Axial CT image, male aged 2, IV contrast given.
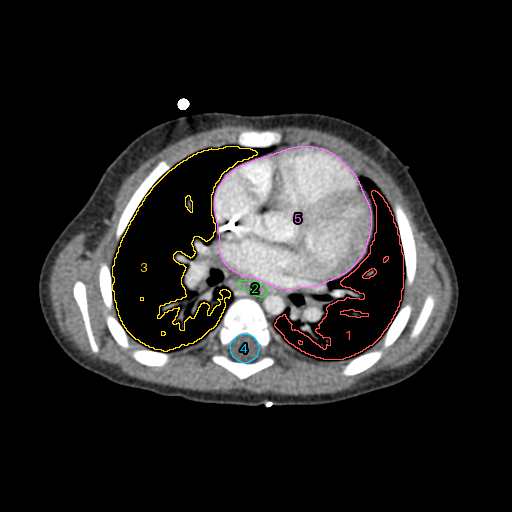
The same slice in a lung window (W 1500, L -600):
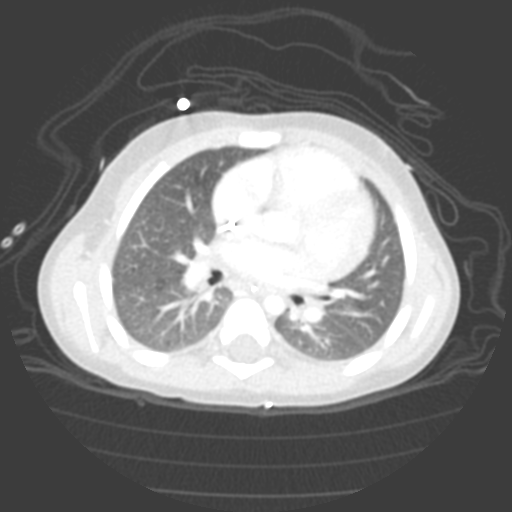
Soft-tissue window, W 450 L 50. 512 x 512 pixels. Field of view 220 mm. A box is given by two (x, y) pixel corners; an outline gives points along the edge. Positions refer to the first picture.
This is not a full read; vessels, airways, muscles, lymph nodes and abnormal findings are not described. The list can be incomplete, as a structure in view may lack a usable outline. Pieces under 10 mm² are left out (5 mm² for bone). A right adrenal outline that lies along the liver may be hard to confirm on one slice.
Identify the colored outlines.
1: left lung
2: esophagus
3: right lung
4: vertebral canal
5: heart
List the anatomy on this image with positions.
[{"structure": "right lung", "location": ["outline (225, 146) (250, 148) (257, 154) (238, 161) (215, 184) (211, 195) (211, 214) (215, 223) (213, 236) (207, 241) (195, 236) (191, 243) (195, 253) (190, 258) (180, 251) (173, 255) (186, 267) (181, 278) (186, 296) (161, 305) (157, 317) (179, 307) (172, 322) (178, 322) (183, 330) (184, 321) (189, 316) (194, 317) (201, 303) (209, 305) (209, 315) (220, 303) (217, 299) (222, 298) (220, 290) (228, 290) (230, 296) (224, 299) (225, 307) (216, 325) (201, 338) (167, 351) (154, 349) (135, 339) (120, 320) (112, 290) (114, 258) (130, 221) (152, 187) (169, 170) (193, 154)"]},
{"structure": "heart", "location": ["outline (297, 146) (327, 150) (349, 167) (369, 204) (371, 228) (361, 257) (345, 273) (310, 287) (277, 288) (237, 273) (224, 263) (219, 251) (214, 196) (222, 180) (236, 167)"]},
{"structure": "vertebral canal", "location": ["outline (240, 334) (249, 334) (253, 336) (259, 346) (257, 356) (248, 362) (241, 362) (237, 360) (232, 356) (230, 352) (229, 347) (231, 341)"]},
{"structure": "esophagus", "location": ["(238, 280)-(267, 297)"]},
{"structure": "left lung", "location": ["outline (372, 190) (377, 191) (387, 203) (399, 235) (404, 273) (399, 306) (387, 328) (372, 345) (343, 359) (315, 357) (289, 343) (274, 323) (285, 314) (293, 330) (308, 336) (324, 349) (326, 344) (330, 344) (328, 337) (323, 338) (315, 331) (326, 315) (326, 307) (346, 297) (364, 297) (362, 293) (342, 286) (340, 281) (370, 252) (376, 231)"]},
{"structure": "bone", "location": ["outline (77, 282) (81, 282) (85, 287) (89, 326) (95, 344) (97, 346) (96, 351) (92, 349) (82, 312) (74, 297) (73, 290)", "(99, 265)-(111, 307)", "(107, 317)-(127, 347)", "outline (161, 162) (164, 162) (168, 166) (168, 168) (153, 182) (146, 191) (125, 227) (118, 235) (118, 224) (126, 206) (138, 188)", "(134, 350)-(167, 366)", "outline (215, 356) (222, 356) (231, 362) (245, 364) (255, 364) (265, 358) (269, 358) (272, 360) (272, 363) (267, 367) (247, 377) (240, 378) (223, 366) (216, 363) (213, 360)", "outline (241, 299) (249, 299) (254, 301) (262, 311) (267, 324) (266, 329) (268, 331) (269, 337) (265, 345) (260, 344) (251, 334) (247, 332) (239, 333) (227, 343) (222, 342) (221, 330) (225, 326) (224, 319) (229, 309)", "(240, 133)-(276, 145)", "(344, 352)-(380, 375)", "(385, 306)-(410, 346)", "outline (397, 208) (400, 208) (409, 223) (415, 245) (416, 265) (413, 279) (411, 282) (409, 281) (407, 274) (405, 254) (397, 219)", "(412, 297)-(433, 336)"]},
{"structure": "body surface (skin)", "location": ["outline (203, 112) (330, 116) (366, 130) (396, 155) (411, 175) (443, 241) (457, 283) (457, 304) (450, 328) (423, 366) (397, 383) (339, 401) (254, 406) (193, 401) (123, 385) (87, 369) (65, 352) (52, 334) (40, 302) (40, 275) (50, 249) (107, 168) (129, 144) (158, 125)"]}]